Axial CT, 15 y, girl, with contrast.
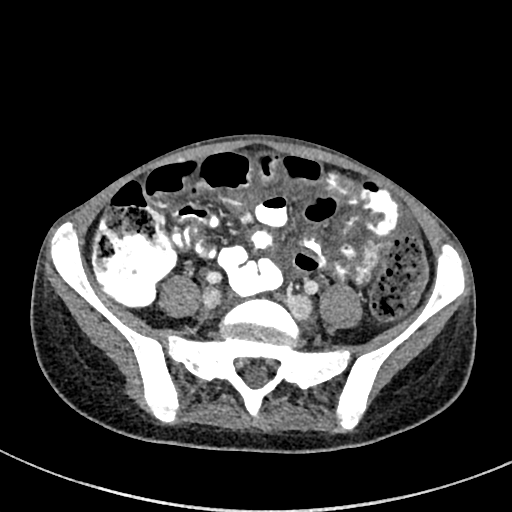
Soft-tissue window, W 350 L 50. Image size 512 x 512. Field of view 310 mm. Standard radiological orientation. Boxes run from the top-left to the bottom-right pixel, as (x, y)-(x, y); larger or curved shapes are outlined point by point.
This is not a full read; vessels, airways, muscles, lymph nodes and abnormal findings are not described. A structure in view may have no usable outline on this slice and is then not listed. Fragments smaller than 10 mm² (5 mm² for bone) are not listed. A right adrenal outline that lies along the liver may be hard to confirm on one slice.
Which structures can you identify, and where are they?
The small intestine is at outline (226, 150) (304, 156) (387, 187) (401, 204) (404, 222) (383, 244) (370, 282) (358, 288) (348, 281) (309, 273) (277, 291) (241, 297) (229, 288) (224, 272) (214, 261) (178, 251) (167, 230) (167, 214) (146, 194) (145, 177) (160, 164). Large intestine: outline (131, 178) (141, 183) (147, 201) (166, 215) (167, 235) (177, 253) (173, 269) (155, 283) (154, 300) (142, 307) (126, 306) (108, 296) (98, 286) (91, 265) (92, 246) (104, 208) (113, 193); outline (405, 229) (414, 230) (421, 238) (427, 263) (427, 280) (417, 303) (405, 316) (384, 322) (378, 320) (372, 313) (369, 304) (370, 290) (378, 273) (387, 241). Bones: outline (68, 222) (77, 238) (86, 279) (98, 299) (125, 326) (140, 335) (154, 339) (161, 346) (177, 399) (177, 407) (171, 421) (158, 418) (148, 404) (144, 396) (144, 384) (138, 361) (126, 337) (57, 270) (51, 253) (52, 239) (57, 230); outline (170, 336) (192, 342) (224, 342) (226, 338) (236, 338) (286, 345) (300, 353) (347, 351) (349, 356) (339, 373) (304, 389) (282, 378) (261, 398) (254, 415) (228, 379) (201, 378) (183, 362) (174, 359) (170, 353) with a hole (240, 356) (276, 358) (281, 365) (271, 381) (253, 390) (235, 372) (232, 362); outline (256, 299) (268, 300) (281, 306) (294, 321) (297, 327) (296, 336) (292, 337) (284, 331) (272, 326) (264, 326) (250, 322) (244, 321) (232, 324) (224, 323) (226, 315) (236, 306); outline (445, 245) (450, 246) (457, 253) (461, 262) (464, 284) (462, 292) (421, 323) (390, 352) (378, 368) (365, 408) (358, 416) (356, 424) (349, 429) (345, 428) (341, 424) (342, 418) (337, 410) (353, 365) (360, 356) (383, 347) (395, 339) (417, 319) (433, 292) (438, 259). The skin surface is at outline (240, 134) (294, 138) (345, 154) (403, 188) (437, 216) (456, 237) (473, 274) (476, 346) (465, 387) (440, 413) (411, 429) (358, 447) (315, 453) (222, 451) (153, 443) (116, 433) (77, 412) (50, 385) (34, 351) (30, 302) (38, 254) (51, 227) (70, 210) (179, 148).